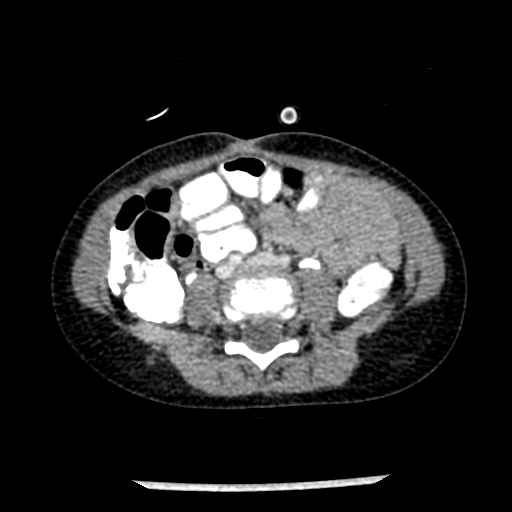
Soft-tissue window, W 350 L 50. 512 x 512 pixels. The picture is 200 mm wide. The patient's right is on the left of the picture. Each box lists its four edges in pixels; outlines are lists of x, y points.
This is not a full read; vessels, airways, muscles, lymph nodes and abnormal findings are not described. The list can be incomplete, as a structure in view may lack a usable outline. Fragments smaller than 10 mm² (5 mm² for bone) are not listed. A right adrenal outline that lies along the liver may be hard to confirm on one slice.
Transverse CT slice, male under 2 years old, with intravenous and oral contrast.
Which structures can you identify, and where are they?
Large bowel: outline (134, 193) (140, 195) (145, 202) (144, 209) (131, 224) (134, 247) (147, 260) (168, 263) (176, 271) (183, 287) (181, 319) (174, 324) (143, 319) (132, 312) (108, 287) (110, 228) (120, 204); outline (238, 154) (254, 154) (266, 159) (281, 173) (288, 187) (300, 192) (312, 187) (321, 201) (311, 209) (296, 211) (282, 194) (269, 202) (232, 193) (255, 235) (256, 244) (249, 253) (234, 250) (217, 262) (209, 262) (182, 216) (178, 188) (186, 180); left=336, top=261, right=393, bottom=316
Small bowel: outline (155, 185) (170, 185) (175, 190) (181, 205) (181, 217) (191, 229) (201, 256) (206, 262) (215, 264) (210, 271) (183, 270) (176, 256) (169, 249) (167, 250) (168, 261) (154, 261) (143, 256) (135, 246) (132, 239) (132, 226) (146, 207) (146, 201) (140, 192); outline (272, 160) (345, 174) (376, 188) (389, 202) (399, 222) (402, 244) (399, 268) (392, 269) (380, 259) (368, 261) (340, 279) (316, 257) (263, 236) (258, 229) (256, 214) (264, 205) (274, 203) (278, 196) (286, 198) (297, 213) (313, 210) (322, 202) (321, 195) (312, 185) (303, 190) (288, 185)
Bone: left=224, top=278, right=292, bottom=320; outline (290, 340) (295, 340) (298, 343) (297, 350) (294, 352) (282, 353) (262, 369) (243, 354) (229, 354) (225, 351) (225, 345) (231, 341) (241, 342) (252, 351) (264, 354) (273, 349) (279, 343); left=280, top=308, right=294, bottom=317
Body surface (skin): outline (285, 130) (323, 134) (368, 152) (413, 181) (444, 214) (459, 241) (467, 277) (463, 321) (447, 356) (419, 382) (386, 397) (353, 403) (247, 409) (169, 405) (131, 393) (98, 374) (67, 342) (56, 320) (51, 297) (54, 256) (82, 200) (118, 167) (159, 144) (199, 132) (224, 132) (240, 138) (255, 138)